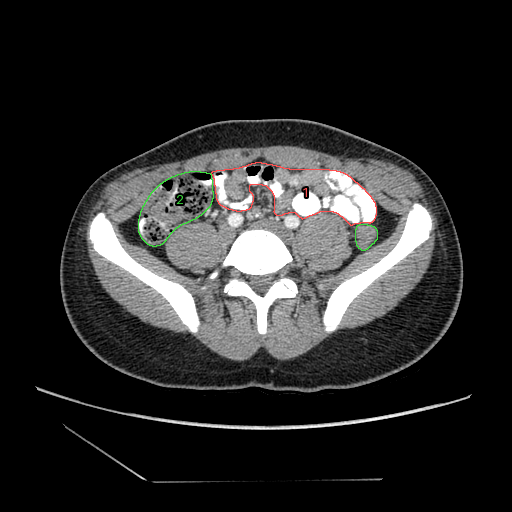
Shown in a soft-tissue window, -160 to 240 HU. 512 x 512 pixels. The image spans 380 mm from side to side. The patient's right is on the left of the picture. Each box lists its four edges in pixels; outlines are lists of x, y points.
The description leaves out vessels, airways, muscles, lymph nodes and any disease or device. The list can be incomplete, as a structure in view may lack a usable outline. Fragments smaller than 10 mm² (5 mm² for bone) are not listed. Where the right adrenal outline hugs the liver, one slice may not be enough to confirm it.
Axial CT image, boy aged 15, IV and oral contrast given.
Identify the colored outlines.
1: small intestine
2: large intestine
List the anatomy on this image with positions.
| Organ or tissue | Where |
|---|---|
| Small intestine | outline (255, 162) (290, 169) (343, 172) (371, 196) (376, 206) (375, 218) (370, 223) (350, 225) (332, 211) (320, 211) (302, 219) (294, 212) (276, 215) (273, 211) (274, 196) (261, 184) (249, 186) (253, 195) (249, 209) (236, 211) (220, 205) (211, 172); 36.0 cm² |
| Large intestine | outline (189, 171) (211, 174) (213, 198) (210, 206) (195, 219) (177, 227) (162, 244) (156, 246) (147, 244) (138, 232) (138, 219) (142, 206) (160, 183) (172, 176); left=355, top=224, right=377, bottom=250; 23.0 cm² |
| Bones | outline (100, 213) (111, 224) (120, 245) (132, 259) (158, 276) (179, 284) (191, 295) (199, 322) (196, 331) (191, 331) (182, 322) (169, 302) (160, 293) (94, 249) (89, 232) (91, 223); left=223, top=229, right=292, bottom=275; outline (283, 278) (290, 279) (296, 285) (297, 292) (293, 297) (277, 297) (272, 301) (267, 309) (266, 331) (262, 334) (257, 329) (257, 313) (255, 304) (244, 295) (234, 296) (224, 291) (224, 288) (231, 281) (242, 281) (256, 295) (264, 297) (270, 288); outline (414, 204) (420, 205) (430, 216) (431, 228) (428, 238) (362, 290) (350, 302) (336, 327) (328, 331) (324, 323) (324, 314) (333, 292) (346, 280) (376, 264) (395, 247) (403, 233) (407, 216) (413, 209) |
| Skin surface | outline (274, 118) (326, 124) (383, 146) (411, 161) (433, 182) (453, 222) (463, 266) (459, 303) (445, 333) (406, 369) (347, 389) (293, 393) (253, 386) (181, 391) (148, 385) (112, 369) (78, 337) (62, 300) (62, 250) (80, 200) (89, 187) (112, 168) (185, 132) (214, 122) |